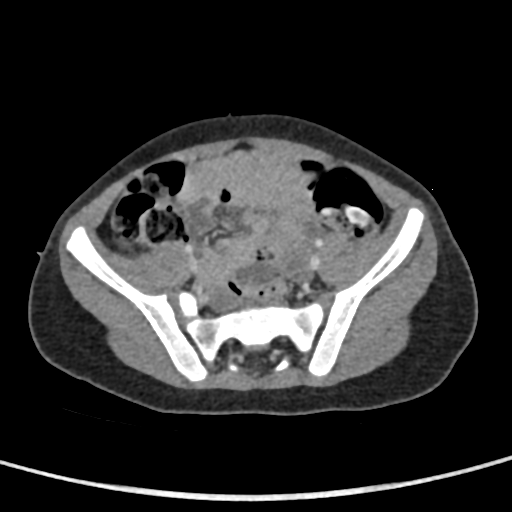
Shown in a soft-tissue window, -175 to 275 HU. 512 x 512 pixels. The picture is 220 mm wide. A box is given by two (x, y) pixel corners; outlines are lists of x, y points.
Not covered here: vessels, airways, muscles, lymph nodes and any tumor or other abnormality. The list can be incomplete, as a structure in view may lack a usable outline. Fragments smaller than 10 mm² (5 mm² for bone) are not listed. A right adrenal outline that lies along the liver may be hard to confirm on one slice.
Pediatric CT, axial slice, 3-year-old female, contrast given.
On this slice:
- Small bowel: outline (239, 150) (295, 152) (328, 163) (328, 167) (318, 173) (311, 194) (311, 215) (321, 234) (310, 259) (294, 261) (286, 276) (278, 275) (247, 286) (227, 276) (221, 287) (206, 290) (199, 283) (190, 229) (176, 200) (184, 190) (191, 163)
- Large bowel: outline (165, 159) (180, 159) (186, 163) (184, 186) (173, 202) (185, 221) (190, 241) (186, 244) (159, 246) (139, 241) (129, 247) (121, 247) (114, 241) (110, 226) (114, 205) (125, 184) (135, 173) (153, 162); (224, 277)-(286, 301); outline (338, 165) (347, 166) (362, 174) (383, 202) (385, 217) (375, 236) (357, 239) (343, 232) (323, 231) (316, 225) (312, 210) (316, 181) (322, 172)
- Gonads: (210, 290)-(234, 312); (290, 262)-(312, 282)
- Bone: outline (78, 227) (85, 230) (91, 244) (106, 264) (127, 283) (143, 294) (166, 296) (179, 330) (206, 371) (203, 379) (193, 381) (183, 374) (142, 311) (130, 299) (87, 268) (67, 248) (72, 233); (179, 292)-(197, 316); outline (313, 304) (318, 304) (323, 314) (311, 345) (305, 351) (300, 349) (287, 334) (276, 335) (263, 344) (249, 345) (231, 336) (221, 342) (213, 358) (208, 360) (187, 329) (188, 324) (195, 319) (205, 322) (251, 309) (283, 307) (298, 310); (230, 366)-(236, 370); (278, 360)-(287, 369); outline (411, 208) (416, 208) (423, 214) (420, 229) (411, 248) (401, 262) (363, 296) (332, 366) (325, 374) (315, 375) (310, 371) (309, 366) (328, 322) (336, 294) (355, 284) (380, 260) (398, 236)
- Body surface (skin): outline (232, 114) (283, 114) (330, 128) (394, 164) (433, 196) (467, 261) (477, 295) (477, 320) (471, 339) (450, 372) (434, 389) (409, 401) (367, 411) (343, 410) (307, 415) (180, 415) (149, 409) (99, 389) (65, 373) (39, 351) (29, 321) (30, 289) (40, 255) (63, 212) (106, 171) (149, 140) (189, 122)